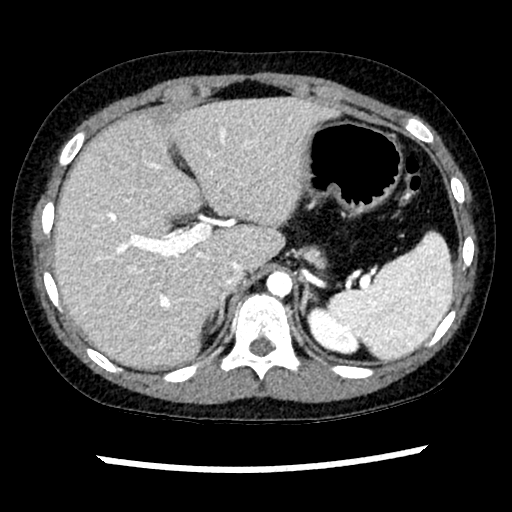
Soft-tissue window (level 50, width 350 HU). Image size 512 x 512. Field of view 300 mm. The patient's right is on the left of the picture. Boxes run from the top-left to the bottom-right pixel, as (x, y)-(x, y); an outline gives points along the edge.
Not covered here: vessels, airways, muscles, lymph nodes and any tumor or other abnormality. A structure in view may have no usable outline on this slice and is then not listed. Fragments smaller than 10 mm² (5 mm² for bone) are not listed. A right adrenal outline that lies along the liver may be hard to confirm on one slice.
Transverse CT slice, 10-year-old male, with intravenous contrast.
On this slice:
| Label | Position |
|---|---|
| Liver | outline (290, 96) (310, 100) (342, 114) (315, 124) (308, 132) (304, 177) (297, 204) (292, 215) (274, 228) (285, 238) (283, 247) (250, 272) (235, 289) (219, 290) (201, 328) (198, 351) (188, 361) (167, 369) (147, 370) (124, 365) (107, 356) (70, 316) (54, 269) (60, 201) (80, 153) (99, 132) (129, 115) (152, 115) (165, 122) (181, 112) (211, 102) |
| Right adrenal | outline (224, 291) (230, 292) (225, 297) (224, 316) (216, 329) (209, 334) (208, 333) (210, 329) (218, 318) (219, 309) (218, 308) (214, 312) (211, 324) (208, 326) (210, 314) (220, 300) (221, 293) |
| Vertebral canal | (249, 335)-(272, 355) |
| Pancreas | (297, 244)-(329, 270) |
| Left adrenal | outline (298, 276) (301, 276) (307, 281) (310, 293) (314, 295) (318, 300) (313, 301) (308, 297) (306, 300) (306, 309) (302, 314) (299, 306) (304, 284) (297, 279) |
| Stomach | outline (344, 119) (389, 132) (399, 142) (402, 155) (402, 172) (393, 192) (380, 206) (362, 214) (346, 212) (331, 195) (315, 201) (306, 191) (306, 165) (313, 130) (322, 124) |
| Left kidney | (307, 307)-(358, 355) |
| Spleen | outline (428, 231) (438, 232) (449, 251) (453, 278) (450, 305) (415, 349) (393, 359) (382, 359) (352, 329) (328, 312) (328, 303) (340, 292) (367, 289) (384, 265) (415, 248) |
| Large bowel | outline (408, 154) (413, 154) (419, 161) (420, 174) (423, 182) (421, 189) (414, 200) (408, 206) (399, 209) (395, 206) (395, 203) (404, 187) (404, 164) (406, 155) |
| Bone | (42, 203)-(54, 232); (44, 273)-(58, 305); outline (78, 134) (83, 135) (83, 139) (79, 149) (70, 161) (64, 164) (62, 163) (60, 161) (60, 157) (64, 148) (69, 141); outline (89, 349) (96, 351) (105, 357) (116, 370) (109, 371) (97, 364) (88, 355) (87, 351); (165, 366)-(195, 382); outline (256, 295) (272, 297) (283, 307) (289, 328) (291, 348) (298, 361) (295, 369) (272, 365) (261, 378) (249, 365) (239, 365) (227, 370) (222, 368) (223, 360) (236, 344) (239, 311) (249, 298) with a hole (262, 336) (270, 339) (276, 349) (266, 356) (259, 357) (251, 353) (248, 346) (254, 338); (333, 366)-(371, 378); outline (411, 119) (420, 122) (426, 127) (432, 136) (432, 139) (430, 141) (424, 141) (416, 137) (406, 128); outline (450, 312) (454, 312) (454, 318) (449, 327) (438, 340) (430, 344) (438, 326); (451, 178)-(464, 202); (462, 237)-(473, 264) |
| Body surface (skin) | outline (175, 50) (320, 50) (352, 54) (408, 75) (430, 90) (452, 113) (471, 142) (487, 178) (495, 217) (495, 258) (487, 300) (475, 334) (459, 363) (433, 390) (401, 405) (330, 421) (264, 424) (183, 421) (106, 407) (75, 389) (50, 362) (26, 317) (12, 262) (10, 218) (14, 189) (24, 158) (45, 118) (80, 83) (121, 62) |